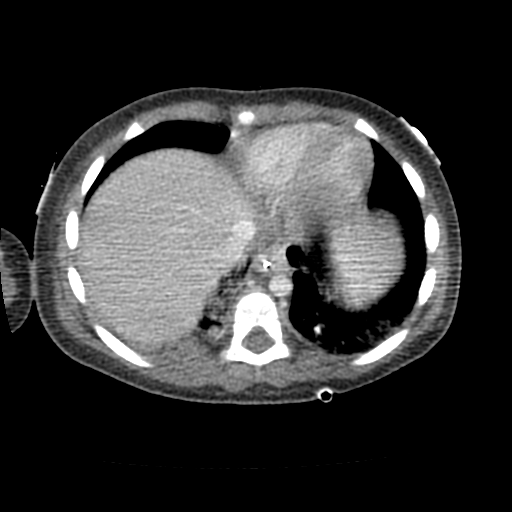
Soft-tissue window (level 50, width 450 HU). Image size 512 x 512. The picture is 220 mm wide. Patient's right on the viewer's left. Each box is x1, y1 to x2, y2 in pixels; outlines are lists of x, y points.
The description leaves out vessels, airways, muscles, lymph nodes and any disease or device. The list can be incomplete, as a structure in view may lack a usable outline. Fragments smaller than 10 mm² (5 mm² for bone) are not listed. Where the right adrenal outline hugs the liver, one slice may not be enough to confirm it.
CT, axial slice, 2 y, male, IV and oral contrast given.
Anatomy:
[{"structure": "vertebral canal", "location": ["x1=242 y1=326 x2=274 y2=353"]},
{"structure": "right lung", "location": ["outline [173, 121, 211, 124, 225, 128, 229, 134, 224, 145, 214, 152, 180, 146, 164, 146, 143, 151, 126, 159, 98, 181, 103, 168, 128, 142, 158, 124]", "outline [233, 270, 244, 276, 245, 286, 233, 305, 230, 323, 219, 333, 219, 337, 222, 340, 221, 347, 214, 353, 206, 353, 193, 347, 183, 346, 171, 349, 170, 347, 193, 327, 206, 298, 218, 281]"]},
{"structure": "left lung", "location": ["outline [374, 143, 397, 164, 417, 199, 423, 222, 423, 272, 413, 303, 399, 317, 397, 324, 363, 351, 332, 353, 309, 341, 290, 319, 295, 273, 305, 274, 312, 280, 324, 305, 361, 316, 388, 296, 402, 281, 408, 267, 406, 224, 390, 208, 370, 203, 376, 164]"]},
{"structure": "heart", "location": ["outline [307, 120, 325, 122, 362, 134, 372, 153, 372, 171, 369, 186, 360, 201, 340, 210, 313, 233, 289, 239, 254, 213, 243, 190, 241, 168, 261, 132, 274, 126]"]},
{"structure": "esophagus", "location": ["x1=255 y1=254 x2=274 y2=274"]},
{"structure": "liver", "location": ["outline [166, 148, 214, 155, 241, 192, 255, 217, 256, 226, 240, 258, 211, 290, 193, 330, 163, 349, 150, 350, 122, 340, 93, 312, 79, 265, 79, 238, 84, 213, 109, 177, 127, 162]", "outline [356, 205, 381, 210, 393, 219, 403, 251, 402, 267, 395, 279, 377, 269, 358, 267, 344, 272, 336, 281, 330, 260, 326, 227, 339, 213]"]},
{"structure": "spleen", "location": ["x1=339 y1=270 x2=390 y2=308"]},
{"structure": "bone", "location": ["x1=65 y1=210 x2=78 y2=248", "x1=68 y1=267 x2=85 y2=302", "x1=81 y1=156 x2=103 y2=194", "outline [97, 325, 109, 332, 149, 365, 141, 366, 118, 355, 100, 337, 95, 327]", "x1=125 y1=122 x2=143 y2=138", "outline [251, 293, 264, 294, 273, 303, 280, 323, 281, 339, 288, 350, 288, 355, 261, 365, 241, 360, 230, 360, 225, 357, 234, 334, 233, 325, 235, 322, 236, 305, 241, 298] with a hole [255, 325, 262, 326, 275, 341, 270, 348, 260, 354, 255, 354, 241, 345, 241, 340]", "x1=238 y1=112 x2=253 y2=123", "outline [402, 330, 407, 331, 405, 337, 389, 352, 378, 359, 368, 363, 357, 364, 354, 362, 361, 356, 371, 351, 388, 338]", "x1=355 y1=119 x2=377 y2=138", "x1=403 y1=162 x2=424 y2=197", "x1=419 y1=267 x2=436 y2=304", "x1=425 y1=214 x2=439 y2=252"]},
{"structure": "body surface (skin)", "location": ["outline [187, 87, 242, 90, 311, 87, 346, 92, 392, 112, 423, 136, 433, 150, 449, 188, 461, 244, 461, 273, 455, 310, 446, 331, 433, 347, 414, 361, 373, 382, 308, 401, 269, 405, 204, 403, 150, 393, 85, 366, 67, 355, 38, 323, 16, 319, 7, 312, 1, 304, 1, 234, 21, 237, 31, 231, 45, 183, 63, 155, 91, 126, 121, 107, 155, 93]"]}]